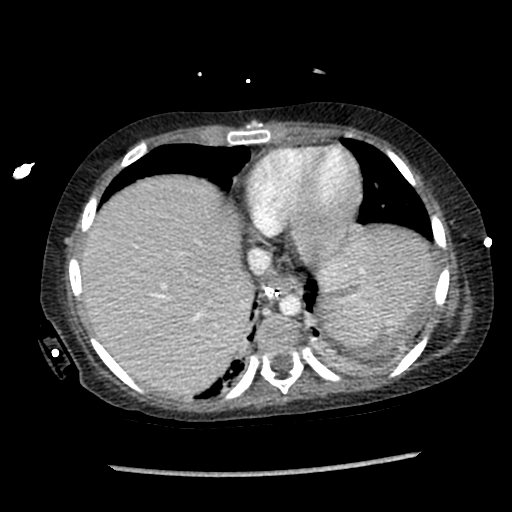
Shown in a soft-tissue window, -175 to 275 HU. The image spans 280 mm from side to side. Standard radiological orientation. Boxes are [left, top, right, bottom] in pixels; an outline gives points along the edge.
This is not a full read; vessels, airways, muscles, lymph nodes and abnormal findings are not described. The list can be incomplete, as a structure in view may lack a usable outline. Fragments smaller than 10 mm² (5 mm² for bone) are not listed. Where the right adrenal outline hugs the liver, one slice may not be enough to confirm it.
Axial CT image, girl aged 8, IV and oral contrast given.
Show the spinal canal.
At [270, 352, 293, 372].
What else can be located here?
- Right lung: outline 170,144 195,144 213,148 244,146 249,151 249,158 229,178 230,183 225,187 203,175 169,171 137,177 107,198 104,197 106,189 125,168 155,148
- Left lung: outline 344,139 369,144 390,160 421,200 429,218 430,237 411,227 391,221 361,222 359,220 360,206 364,199 364,176 358,160 342,142
- Heart: outline 316,141 338,141 351,152 361,170 363,194 348,230 315,261 313,270 309,271 287,234 266,238 248,227 236,200 236,182 243,168 259,152 275,146
- Esophagus: [262, 275, 287, 303]
- Liver: outline 167,177 199,182 214,190 227,203 239,224 240,257 253,284 247,321 227,367 207,385 181,397 152,392 107,349 90,321 82,281 86,241 102,208 133,185; outline 387,228 396,228 419,238 431,259 430,283 423,299 392,335 384,330 385,291 377,277 369,277 326,295 318,275 321,260 336,246
- Spleen: outline 371,280 378,280 383,292 383,313 379,334 365,351 351,352 340,347 329,336 322,320 320,306 324,301 347,294
- Bones: [69, 260, 81, 294]; [81, 199, 96, 229]; outline 92,340 95,340 102,345 104,349 127,374 133,383 137,386 137,389 134,389 125,383 106,365 94,348; [122, 143, 145, 165]; outline 251,356 255,356 259,362 255,369 251,382 239,395 234,397 227,397 227,395 236,386 247,371 250,364 249,362; [228, 130, 271, 144]; outline 294,352 296,352 299,356 299,360 303,367 299,376 287,389 287,392 283,393 277,386 271,384 262,375 262,357 265,356 269,361 269,367 275,374 273,378 276,380 285,380 292,375 290,371 293,368; outline 305,348 309,348 313,356 321,364 335,374 338,378 336,380 330,380 321,376 303,357 302,350; outline 388,152 393,153 406,165 414,179 414,183 411,183 403,175 389,156; outline 424,339 425,345 419,355 403,371 396,375 392,375 392,373 399,365 402,359; [432, 217, 445, 246]; [435, 270, 449, 303]
- Skin surface: outline 308,102 355,104 393,116 414,129 437,150 470,194 489,238 493,276 493,312 489,329 475,357 455,376 421,391 358,407 301,415 190,423 120,409 97,397 48,350 49,326 40,297 42,264 50,225 62,193 76,169 111,134 149,116 168,112 247,110